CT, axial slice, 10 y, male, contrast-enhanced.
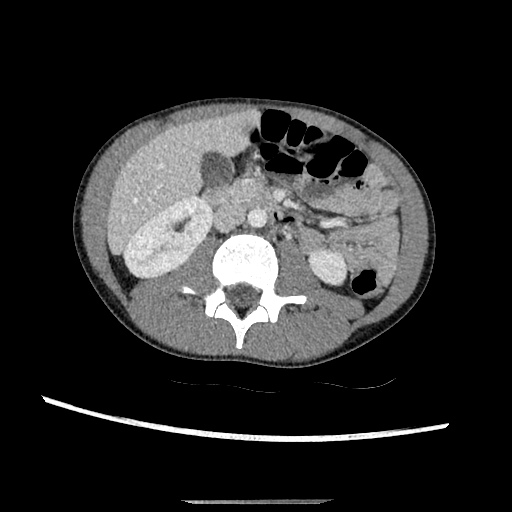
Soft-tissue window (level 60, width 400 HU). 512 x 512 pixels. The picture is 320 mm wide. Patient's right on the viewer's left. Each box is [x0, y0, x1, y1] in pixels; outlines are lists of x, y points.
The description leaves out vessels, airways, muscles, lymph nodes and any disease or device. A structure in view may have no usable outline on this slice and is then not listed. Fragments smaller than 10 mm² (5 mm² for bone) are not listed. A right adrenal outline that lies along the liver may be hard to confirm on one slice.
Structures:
| Structure | Location |
|---|---|
| Liver | outline 253,108 258,113 245,142 230,154 204,149 197,159 199,189 176,199 144,220 128,237 121,252 114,255 107,241 109,202 118,173 132,153 160,132 178,124 |
| Right kidney | outline 191,195 201,198 212,210 212,223 206,235 186,260 175,269 149,278 133,275 123,257 124,249 132,235 151,217 |
| Gallbladder | outline 207,150 221,152 230,159 233,166 234,174 231,181 228,184 220,186 208,186 202,182 199,174 199,159 201,154 |
| Duodenum | outline 239,177 259,178 266,182 269,186 270,194 280,204 303,216 301,225 294,231 282,232 271,225 267,212 263,208 247,208 235,201 224,202 216,208 201,195 202,190 206,187 219,188 228,186 |
| Large intestine | outline 265,108 281,109 301,120 343,136 355,144 355,147 342,158 333,179 327,185 322,186 311,181 305,172 306,162 285,151 281,150 260,163 250,158 249,133; outline 366,267 375,268 377,270 378,281 382,291 374,297 360,298 356,296 352,291 350,287 350,279 356,271 |
| Small intestine | outline 356,148 361,149 382,171 398,197 395,213 399,218 399,248 395,273 386,288 381,285 376,267 362,266 350,272 345,259 334,249 321,247 304,254 294,236 301,227 309,226 327,234 336,228 350,228 353,220 346,215 309,207 281,185 260,175 262,164 283,152 303,161 307,179 325,188 334,180 343,159 |
| Left kidney | outline 322,249 334,251 341,257 345,263 346,275 345,280 341,285 331,285 324,282 311,269 309,265 310,255 314,251 |
| Bones | [183, 287, 194, 293]; outline 242,234 263,238 273,248 277,259 274,293 281,297 302,295 306,300 303,303 283,304 274,322 268,319 266,322 253,323 246,330 242,346 238,348 232,325 223,318 207,315 205,299 221,285 212,271 217,250 232,236 with a hole 239,281 246,281 263,290 260,304 243,320 238,319 222,302 225,298 221,287 |
| Skin surface | outline 229,96 312,104 343,114 391,145 413,169 425,190 435,228 435,252 427,283 413,306 397,322 343,355 305,367 274,367 243,361 190,359 167,353 142,340 114,315 82,266 74,242 74,205 82,177 98,151 117,132 143,116 193,100 |